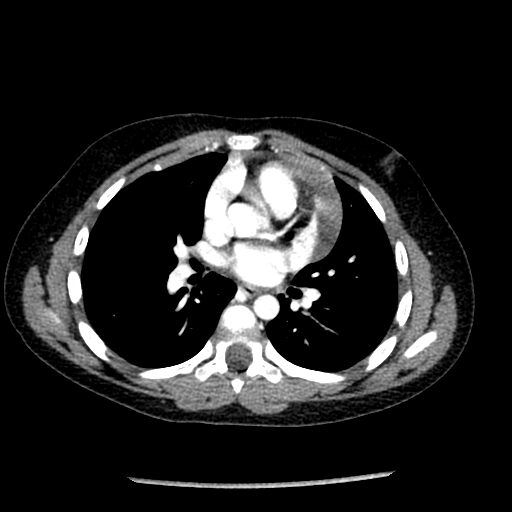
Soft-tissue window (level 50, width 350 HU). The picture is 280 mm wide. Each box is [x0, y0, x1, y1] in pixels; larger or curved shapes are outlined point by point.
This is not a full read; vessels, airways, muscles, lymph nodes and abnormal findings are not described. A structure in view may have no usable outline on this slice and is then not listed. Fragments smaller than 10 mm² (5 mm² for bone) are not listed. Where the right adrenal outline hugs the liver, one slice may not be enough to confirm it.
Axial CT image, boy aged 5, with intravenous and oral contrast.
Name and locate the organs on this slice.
Spinal canal: [226, 344, 251, 368]. The right lung is at outline 206,154 222,154 225,161 205,193 199,238 188,244 179,232 175,236 171,250 176,262 167,274 165,292 174,296 182,289 185,291 173,309 179,312 192,298 192,291 198,285 190,282 194,274 202,279 211,272 217,274 232,282 235,291 221,310 211,334 195,354 172,365 138,365 106,342 86,310 82,270 88,240 102,211 120,191 147,174 161,172 with a hole 186,316 188,324 192,328 178,336 177,332; [194, 263, 200, 270]. Left lung at outline 339,181 367,203 387,239 395,270 395,307 383,336 360,359 342,369 312,369 287,359 274,346 266,329 280,313 280,298 283,297 288,300 292,312 314,321 324,332 335,336 340,334 312,312 313,304 321,298 322,292 317,287 294,283 301,270 323,260 338,241 344,221 with a hole 353,253 358,258 348,264 346,260 with a hole 332,264 336,273 329,278 325,273. Heart at outline 247,159 274,160 291,167 308,182 317,204 314,242 309,259 294,274 271,285 249,283 222,270 214,260 204,234 205,203 211,185 226,166. Esophagus: [240, 284, 259, 297]. The bones are at [68, 272, 81, 302]; [74, 228, 88, 254]; outline 81,323 84,323 89,326 102,341 104,345 104,358 98,356 85,342 79,329; [97, 179, 123, 208]; outline 208,342 210,342 211,344 210,355 196,364 191,369 191,371 185,373 177,373 167,378 148,378 143,375 145,372 150,370 175,366 189,360 195,356; outline 220,342 230,342 225,348 224,353 224,359 227,367 226,370 221,373 215,371 205,379 199,379 196,376 197,369 201,368 214,359 216,356 216,346; [223, 306, 254, 329]; [228, 136, 255, 148]; [231, 379, 243, 392]; outline 249,342 257,342 261,345 262,359 279,370 281,377 278,381 270,381 261,374 251,376 247,372 249,366 253,361 252,349 248,345; outline 268,342 275,351 288,362 308,370 334,374 339,376 340,379 335,382 317,382 286,373 266,355 266,346; outline 361,187 365,188 381,206 385,218 383,220 379,218 366,199 360,189; outline 392,337 395,339 392,350 378,365 371,369 368,369 371,355 383,342; [395, 242, 407, 273]; [397, 292, 411, 325]; outline 430,332 435,332 435,338 428,345 410,357 405,355 405,352 420,337. Skin surface: outline 180,113 235,117 297,116 326,120 365,132 403,155 450,223 469,262 474,289 473,322 467,342 451,368 419,394 383,411 327,425 275,428 159,420 77,385 40,360 15,330 1,298 1,275 22,224 41,198 94,141 135,121.